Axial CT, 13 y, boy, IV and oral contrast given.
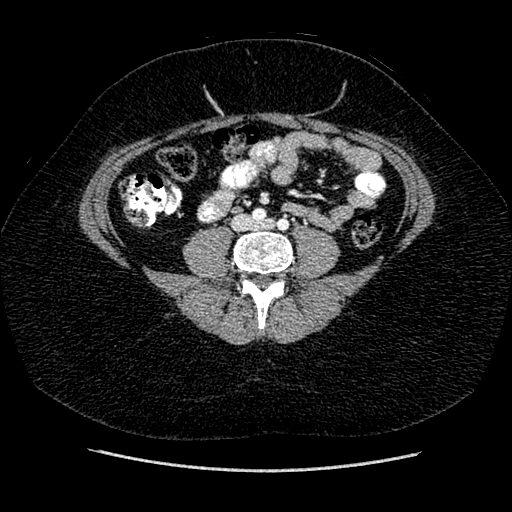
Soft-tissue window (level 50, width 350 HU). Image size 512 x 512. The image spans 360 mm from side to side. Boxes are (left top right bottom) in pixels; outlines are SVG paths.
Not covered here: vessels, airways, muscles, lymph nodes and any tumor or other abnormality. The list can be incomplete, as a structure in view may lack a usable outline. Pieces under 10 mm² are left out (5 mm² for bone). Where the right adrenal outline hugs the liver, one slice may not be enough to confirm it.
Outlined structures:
Large intestine at outline M178 142L189 143L196 151L193 176L187 181L176 182L182 193L179 208L170 214L159 211L155 221L150 225L141 227L132 225L123 214V205L118 196V182L133 172L156 171L167 174L168 171L156 159V152L160 148L172 146Z; (211 122 265 162); (352 213 383 250). Small intestine: outline M294 130L322 133L327 138L340 137L352 145L376 151L382 160L377 171L385 180V189L375 200L376 207L355 208L353 215L333 232L313 225L305 216L282 211L280 207L284 202H294L307 207L316 206L328 218L332 208L348 203V190L356 188L353 181L360 172L352 169L339 153L330 147L315 150L300 146L295 149L299 164L291 182L281 185L271 179L270 172L280 163L276 159L248 187L238 191L225 216L211 223L197 219L196 210L200 202L217 187L220 173L226 166L247 159L248 151L259 142L277 135L283 137Z. Skeleton: (233 232 292 273); outline M244 280L250 281L262 292L273 283L283 282V293L280 296H274L271 299L267 307L264 326L262 328L258 326V309L252 295L250 293L242 292Z. Outer skin contour: outline M253 36L314 40L379 66L420 102L474 160L505 203L510 217V294L499 332L472 390L442 415L397 433L361 439L296 435L207 443L153 441L107 429L53 402L37 387L24 363L2 298L0 271L1 226L24 188L96 98L135 68L169 52Z.